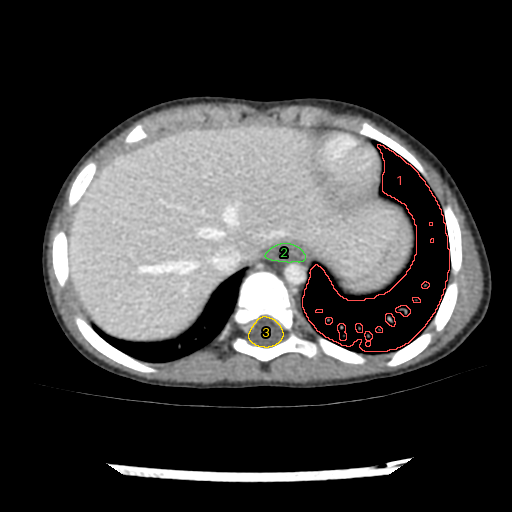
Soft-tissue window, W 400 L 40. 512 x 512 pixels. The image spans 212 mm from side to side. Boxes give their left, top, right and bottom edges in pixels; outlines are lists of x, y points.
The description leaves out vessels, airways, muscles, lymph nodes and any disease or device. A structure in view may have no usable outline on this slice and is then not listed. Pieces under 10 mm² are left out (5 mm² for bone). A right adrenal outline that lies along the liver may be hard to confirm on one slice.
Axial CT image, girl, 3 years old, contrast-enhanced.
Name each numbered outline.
1: left lung
2: esophagus
3: vertebral canal
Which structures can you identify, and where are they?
Liver: outline (232, 125) (270, 125) (314, 132) (313, 164) (323, 186) (338, 205) (352, 208) (376, 197) (401, 211) (397, 233) (385, 256) (369, 273) (354, 279) (342, 279) (299, 243) (280, 240) (264, 249) (256, 260) (224, 275) (191, 322) (177, 333) (160, 339) (138, 340) (105, 331) (85, 310) (70, 268) (70, 233) (89, 185) (110, 160) (134, 148) (181, 132)
Right lung: outline (236, 273) (241, 273) (237, 297) (225, 323) (209, 342) (185, 355) (169, 361) (146, 361) (124, 352) (105, 337) (105, 335) (133, 343) (174, 340) (196, 322) (212, 294) (224, 281)
Vertebral canal: left=248, top=316, right=283, bottom=347
Esophagus: left=264, top=243, right=305, bottom=262
Left lung: outline (377, 144) (410, 164) (435, 197) (445, 223) (449, 270) (435, 312) (408, 343) (387, 351) (364, 351) (359, 347) (360, 339) (346, 346) (317, 331) (304, 312) (302, 297) (310, 269) (315, 264) (324, 270) (341, 296) (348, 300) (363, 300) (388, 291) (406, 273) (414, 259) (416, 226) (406, 206) (382, 191) (384, 161)
Heart: outline (327, 129) (340, 130) (359, 137) (368, 143) (378, 156) (380, 175) (377, 189) (360, 203) (342, 205) (331, 194) (322, 179) (315, 154) (318, 138)
Spleen: outline (404, 217) (407, 219) (411, 228) (412, 245) (406, 260) (399, 270) (386, 283) (376, 289) (370, 291) (355, 291) (348, 289) (345, 286) (346, 283) (356, 282) (365, 278) (382, 264) (398, 236)
Bone: left=52, top=233, right=68, bottom=284; left=70, top=164, right=95, bottom=203; outline (78, 319) (85, 322) (96, 334) (112, 347) (133, 360) (150, 368) (151, 371) (139, 371) (133, 369) (113, 360) (100, 352) (84, 337) (76, 322); left=127, top=126, right=145, bottom=142; outline (291, 336) (294, 336) (300, 340) (312, 344) (315, 347) (315, 353) (309, 356) (298, 351) (287, 351) (270, 359) (261, 360) (252, 355) (237, 350) (234, 346) (235, 342) (241, 339) (251, 346) (271, 348) (284, 342); left=236, top=272, right=291, bottom=327; left=320, top=340, right=362, bottom=363; outline (365, 124) (390, 138) (404, 148) (415, 158) (419, 163) (421, 169) (416, 167) (402, 155) (381, 141) (363, 134) (361, 130); left=390, top=334, right=429, bottom=365; left=435, top=284, right=457, bottom=329; left=445, top=209, right=461, bottom=270
Body surface (skin): outline (196, 96) (338, 100) (382, 116) (422, 145) (453, 181) (485, 249) (490, 271) (490, 295) (486, 310) (471, 333) (448, 354) (424, 367) (372, 381) (332, 387) (168, 387) (120, 375) (85, 356) (58, 323) (44, 284) (43, 240) (52, 206) (75, 165) (109, 131) (147, 108)